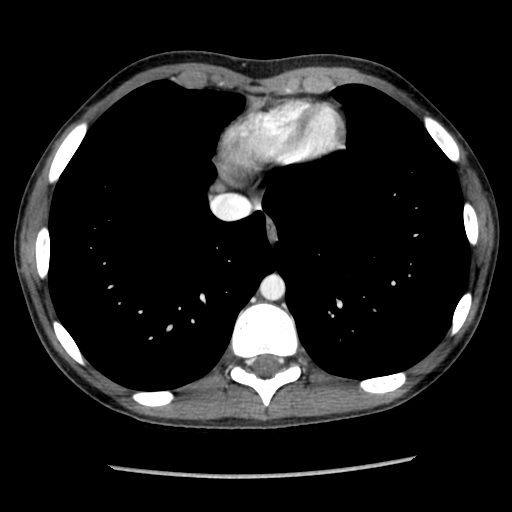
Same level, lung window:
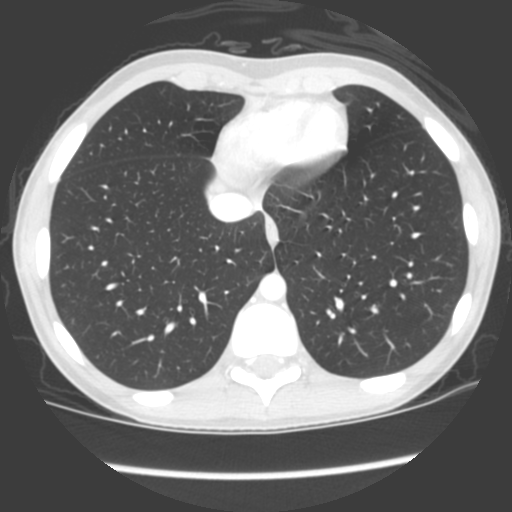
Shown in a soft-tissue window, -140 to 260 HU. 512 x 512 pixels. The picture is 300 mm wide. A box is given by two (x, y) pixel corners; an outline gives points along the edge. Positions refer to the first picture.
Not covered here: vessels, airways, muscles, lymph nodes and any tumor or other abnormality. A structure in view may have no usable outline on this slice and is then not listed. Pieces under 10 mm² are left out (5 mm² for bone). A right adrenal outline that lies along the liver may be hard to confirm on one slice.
CT, axial slice, 14-year-old male.
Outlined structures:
[{"structure": "spinal canal", "location": ["(253, 353)-(279, 377)"]},
{"structure": "right lung", "location": ["outline (159, 80) (167, 80) (186, 90) (214, 90) (243, 97) (243, 107) (221, 129) (217, 138) (210, 158) (215, 175) (205, 189) (205, 197) (210, 212) (223, 222) (237, 222) (255, 212) (263, 215) (265, 236) (273, 251) (273, 270) (260, 280) (238, 311) (223, 352) (206, 373) (169, 389) (134, 389) (97, 369) (58, 316) (48, 278) (50, 209) (62, 173) (96, 121) (134, 90) with a hole (201, 291) (206, 295) (205, 306) (198, 297)"], "area": "about 166.7 cm² on this slice"},
{"structure": "left lung", "location": ["outline (348, 84) (373, 88) (402, 106) (420, 122) (444, 154) (457, 177) (463, 231) (469, 249) (465, 288) (438, 343) (404, 369) (363, 378) (327, 371) (303, 345) (296, 320) (286, 302) (286, 282) (276, 269) (274, 260) (280, 240) (278, 228) (262, 206) (272, 177) (283, 168) (327, 160) (346, 148) (346, 107) (333, 91) with a hole (335, 297) (344, 302) (340, 310) (335, 306)"], "area": "about 142.2 cm² on this slice"},
{"structure": "heart", "location": ["outline (287, 97) (310, 98) (333, 105) (345, 124) (343, 146) (305, 161) (267, 165) (240, 188) (223, 182) (216, 169) (216, 152) (226, 127) (238, 116) (258, 106)"], "area": "about 26.6 cm² on this slice"},
{"structure": "esophagus", "location": ["(266, 218)-(275, 233)"]},
{"structure": "skeleton", "location": ["(35, 229)-(49, 276)", "outline (82, 124) (85, 126) (85, 132) (78, 146) (59, 175) (55, 179) (50, 180) (50, 167) (56, 152) (67, 136) (76, 127)", "outline (55, 323) (59, 324) (68, 333) (75, 343) (82, 361) (81, 363) (75, 360) (60, 343) (55, 333)", "(134, 391)-(172, 406)", "outline (294, 366) (297, 366) (299, 368) (299, 376) (295, 380) (284, 383) (279, 386) (272, 394) (267, 405) (264, 404) (260, 395) (254, 388) (247, 384) (236, 381) (231, 376) (231, 371) (234, 368) (238, 367) (246, 373) (252, 373) (261, 380) (266, 380) (271, 379) (277, 373) (288, 370)", "outline (258, 304) (275, 306) (291, 319) (296, 338) (296, 348) (293, 353) (288, 355) (259, 353) (251, 357) (244, 357) (234, 352) (232, 340) (236, 323) (248, 308)", "(361, 373)-(404, 393)", "outline (427, 118) (436, 122) (454, 141) (458, 149) (457, 159) (451, 159) (432, 137) (426, 127)", "outline (467, 294) (470, 296) (471, 299) (469, 310) (461, 326) (457, 331) (453, 332) (454, 312) (460, 300)", "(464, 204)-(478, 243)"]},
{"structure": "outer skin contour", "location": ["outline (177, 50) (200, 50) (243, 58) (341, 54) (371, 60) (392, 69) (412, 84) (467, 142) (485, 172) (497, 207) (499, 244) (495, 268) (483, 313) (467, 345) (454, 362) (416, 396) (380, 413) (299, 427) (231, 430) (167, 427) (137, 421) (105, 407) (76, 386) (51, 359) (30, 318) (14, 259) (16, 219) (26, 184) (58, 130) (109, 78) (137, 60)"]}]